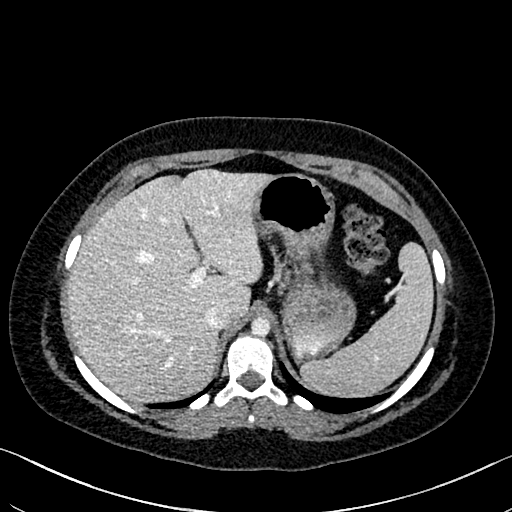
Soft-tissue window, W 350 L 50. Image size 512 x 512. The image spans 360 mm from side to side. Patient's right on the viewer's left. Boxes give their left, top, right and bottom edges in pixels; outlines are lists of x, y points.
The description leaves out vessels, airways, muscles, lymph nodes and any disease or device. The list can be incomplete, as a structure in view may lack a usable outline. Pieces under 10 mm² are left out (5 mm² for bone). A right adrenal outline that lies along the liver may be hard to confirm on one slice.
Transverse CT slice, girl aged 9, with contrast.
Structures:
The liver is at outline (207, 168) (220, 173) (271, 176) (256, 192) (251, 204) (253, 231) (261, 255) (261, 274) (251, 286) (248, 308) (242, 316) (231, 318) (224, 303) (212, 305) (203, 314) (205, 325) (218, 337) (218, 349) (211, 378) (202, 389) (185, 397) (163, 401) (126, 397) (103, 382) (78, 351) (69, 315) (69, 284) (74, 265) (91, 228) (128, 195) (164, 176) (183, 178) (190, 172). Right lung: left=170, top=400, right=189, bottom=406. Spinal canal at left=241, top=371, right=262, bottom=389. Stomach: outline (287, 173) (313, 178) (333, 196) (335, 214) (331, 236) (325, 247) (326, 273) (348, 294) (356, 312) (352, 328) (334, 349) (299, 364) (288, 349) (283, 328) (282, 301) (293, 279) (284, 241) (275, 232) (259, 234) (253, 211) (258, 192) (276, 176). The left lung is at outline (287, 373) (302, 388) (304, 388) (308, 392) (316, 394) (318, 396) (322, 396) (324, 398) (357, 400) (359, 398) (380, 397) (380, 399) (372, 405) (362, 407) (354, 411) (328, 411) (321, 407) (317, 407) (310, 400) (301, 395) (289, 383) (285, 375). The spleen is at outline (409, 242) (423, 249) (432, 278) (432, 313) (420, 350) (398, 377) (376, 393) (342, 396) (312, 388) (301, 376) (301, 366) (327, 359) (355, 343) (396, 304) (396, 294) (405, 282) (398, 255). The large intestine is at outline (350, 202) (357, 202) (366, 212) (378, 215) (383, 219) (386, 232) (385, 243) (390, 251) (389, 258) (383, 265) (380, 274) (363, 284) (356, 281) (361, 277) (361, 272) (348, 265) (343, 243) (345, 235) (343, 211). The bones are at outline (76, 236) (79, 236) (81, 239) (80, 245) (76, 252) (74, 260) (67, 267) (65, 261) (66, 253) (69, 245); outline (76, 356) (83, 362) (86, 367) (103, 385) (128, 405) (133, 411) (131, 412) (122, 409) (114, 405) (99, 394) (82, 375) (75, 360); left=190, top=394, right=208, bottom=409; outline (244, 337) (256, 338) (264, 342) (269, 348) (272, 357) (271, 382) (284, 394) (286, 403) (278, 404) (266, 395) (259, 395) (253, 398) (234, 395) (223, 405) (219, 406) (215, 403) (216, 396) (226, 387) (230, 380) (228, 367) (230, 347) (239, 338) with a hole (249, 363) (266, 379) (253, 392) (247, 391) (235, 381) (247, 369); left=294, top=396, right=312, bottom=409; outline (430, 348) (433, 349) (431, 359) (418, 380) (395, 401) (382, 409) (375, 411) (398, 390); left=432, top=250, right=445, bottom=282. Skin surface at outline (203, 116) (307, 118) (353, 126) (399, 150) (439, 188) (477, 249) (489, 280) (494, 307) (493, 337) (481, 376) (465, 402) (444, 423) (403, 445) (314, 469) (222, 471) (110, 445) (60, 423) (34, 401) (18, 373) (8, 331) (12, 282) (34, 229) (71, 181) (109, 147) (157, 124).